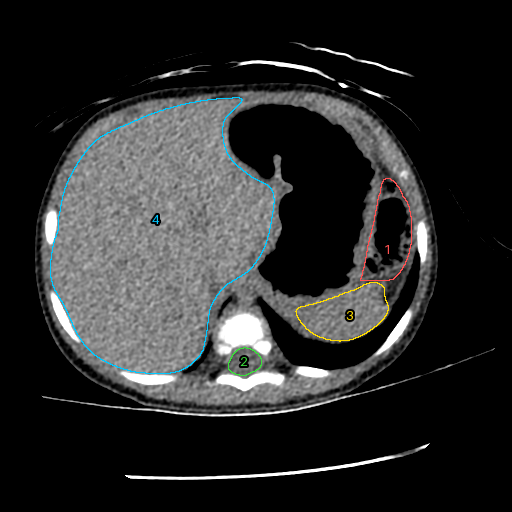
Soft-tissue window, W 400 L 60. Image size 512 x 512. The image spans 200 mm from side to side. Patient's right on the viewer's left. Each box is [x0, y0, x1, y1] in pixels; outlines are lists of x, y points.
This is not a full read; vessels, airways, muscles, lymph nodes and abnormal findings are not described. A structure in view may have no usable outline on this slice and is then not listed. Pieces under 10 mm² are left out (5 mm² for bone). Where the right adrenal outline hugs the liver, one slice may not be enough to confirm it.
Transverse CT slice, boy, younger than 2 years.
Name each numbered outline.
1: large bowel
2: vertebral canal
3: spleen
4: liver
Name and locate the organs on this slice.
Liver: outline 232,97 242,100 223,122 226,151 239,167 267,184 273,192 273,211 265,246 253,266 228,283 216,296 209,310 203,350 190,365 170,373 135,372 112,365 83,344 50,277 52,246 68,178 87,148 111,130 165,108; area 65.6 cm²
Stomach: outline 264,99 306,104 330,114 363,141 379,167 377,193 359,276 349,288 313,301 277,303 260,293 253,283 254,273 271,236 276,194 268,182 251,174 233,159 226,145 224,128 228,118 240,106; area 33.1 cm²
Vertebral canal: [228, 347, 261, 375]
Left lung: outline 413,266 416,268 417,279 409,304 375,350 350,365 329,368 294,363 278,344 263,309 265,305 300,340 330,346 351,344 371,334 390,317 402,295; area 5.3 cm²
Spleen: outline 369,282 377,282 384,287 388,310 376,326 358,337 340,341 319,337 306,329 296,315 295,311 300,306 337,296; area 5.5 cm²
Large bowel: outline 385,178 390,178 396,183 409,206 411,216 409,253 402,269 393,279 360,280 377,199 381,183; area 5.5 cm²
Bone: [45, 211, 56, 243]; outline 52,293 57,296 62,305 78,340 75,340 60,323 53,308 51,300; [121, 372, 174, 384]; outline 261,372 280,374 283,376 283,380 278,385 269,382 259,383 244,391 229,384 221,384 216,382 216,380 223,374 235,375 245,379 253,374; [219, 313, 270, 354]; [297, 367, 328, 377]; outline 408,311 410,312 409,320 401,334 388,348 377,353 402,317; [417, 222, 427, 261]
Body surface (skin): outline 214,82 309,82 356,96 366,102 399,139 427,193 435,228 435,271 421,318 407,344 390,363 360,387 334,401 267,415 206,417 156,411 119,397 83,375 60,350 48,328 34,267 36,222 52,171 74,131 93,112 125,96 162,86